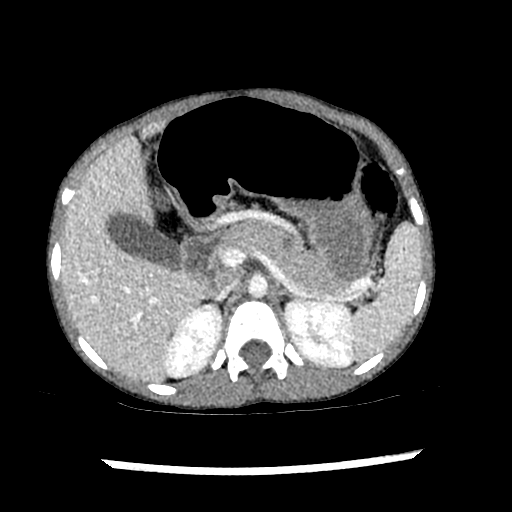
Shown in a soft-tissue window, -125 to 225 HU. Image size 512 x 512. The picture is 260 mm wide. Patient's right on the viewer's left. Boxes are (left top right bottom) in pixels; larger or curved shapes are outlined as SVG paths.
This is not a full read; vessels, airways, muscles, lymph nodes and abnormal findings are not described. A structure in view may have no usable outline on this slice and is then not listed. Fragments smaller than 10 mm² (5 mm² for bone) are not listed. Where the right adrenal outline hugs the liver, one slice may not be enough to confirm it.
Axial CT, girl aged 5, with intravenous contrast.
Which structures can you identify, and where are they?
Spinal canal: outline M251 339H258L263 341L270 350L269 356L260 366L257 367H253L248 364L240 353L242 345Z
Liver: outline M129 136L138 141L153 219L150 221L127 210H116L106 217L105 231L115 247L127 256L170 271L181 270L206 290L201 301L174 326L162 356L165 377L158 382L136 379L116 370L82 336L72 320L62 279L64 225L78 184L105 151Z; (139 120 165 139)
Gallbladder: outline M117 212H125L142 218L171 239L177 245L179 267L170 269L163 264L136 257L123 251L112 240L107 230L108 217Z
Spleen: outline M402 222H408L418 229L422 250V266L413 305L401 329L380 351L356 360L353 318L380 295L385 278L386 250L393 233Z
Stomach: outline M237 94L256 95L305 110L332 122L354 139L360 154L355 182L367 206L370 224L369 266L362 277L354 281L338 278L313 245L306 224L284 213L272 197L237 190L229 196L227 210L221 216L208 222H197L187 214L175 191L162 181L157 170V147L159 137L168 124L182 112Z
Pancreas: outline M242 221L258 222L279 230L282 245L286 250L302 251L317 257L325 270L340 281L345 289L334 294L306 291L298 287L269 257L260 251L248 252L236 245L225 246L224 232L232 225Z; (351 295 363 305)
Duodenum: outline M218 231L222 233L223 240L217 251L216 257L221 264L230 269L231 279L225 286L215 289L199 282L184 269L181 263L180 249L183 241L187 238Z
Small intestine: (143 141 156 163); outline M153 185L159 186L169 199L170 209L168 211H157L150 193V187Z; (283 232 303 249)
Large intestine: outline M364 158L375 159L387 169L397 184L401 200L399 208L386 223L381 243L376 249H372L370 209L357 181L360 165Z
Right kidney: outline M206 303L216 304L220 311L222 331L217 348L209 363L201 371L187 377H170L164 369V356L174 331L186 315Z
Left kidney: outline M291 300L336 302L347 310L351 323L353 350L352 359L347 366L323 367L312 363L301 353L286 324L285 305Z
Bones: (51 244 60 278); (62 188 74 204); outline M80 337L83 338L101 358L106 365L105 368L100 367L87 356L79 344L78 339Z; (148 383 175 395); outline M251 301L261 302L270 308L283 337L284 346L291 344L301 358L302 364L298 365L284 352L282 353L287 364L286 374L282 378L272 367H263L273 352L266 341L255 337L245 341L238 350V355L247 367L237 373L235 381L232 380L228 371L229 358L227 354L218 368L212 367L218 351L225 350L230 320L236 309Z; (354 353 383 374); (410 198 423 224); (413 281 425 314)
Skin surface: outline M248 89L288 90L311 96L363 116L395 143L413 172L431 224L435 272L427 313L410 345L392 365L368 383L336 399L202 410L179 409L136 399L106 382L82 361L68 342L54 312L46 273V244L56 193L79 155L112 127L173 100Z